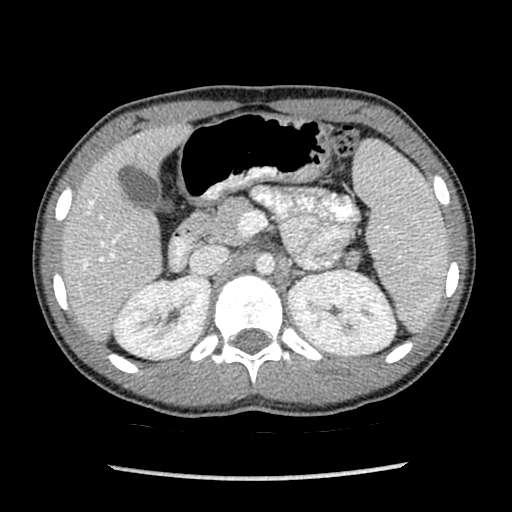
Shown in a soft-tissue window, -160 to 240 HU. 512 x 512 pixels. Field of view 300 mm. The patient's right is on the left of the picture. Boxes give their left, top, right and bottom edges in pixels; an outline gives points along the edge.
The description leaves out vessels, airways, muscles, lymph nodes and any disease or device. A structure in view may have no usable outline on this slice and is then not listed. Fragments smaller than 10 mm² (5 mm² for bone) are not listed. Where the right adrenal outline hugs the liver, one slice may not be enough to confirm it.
Transverse CT slice, male aged 12, IV and oral contrast given.
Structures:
Liver: outline (178, 123) (189, 124) (192, 128) (183, 141) (162, 159) (159, 180) (131, 163) (124, 163) (116, 170) (117, 184) (127, 201) (137, 210) (153, 213) (157, 220) (163, 267) (155, 279) (133, 291) (123, 302) (111, 321) (111, 340) (101, 344) (87, 332) (70, 307) (63, 274) (63, 241) (68, 212) (83, 180) (114, 145) (137, 132). Right kidney: outline (188, 275) (200, 276) (210, 284) (205, 323) (193, 345) (181, 355) (162, 360) (143, 358) (123, 348) (114, 336) (113, 322) (127, 300) (151, 283) (173, 281). Gallbladder at left=117, top=165, right=159, bottom=209. Duodenum: outline (202, 208) (212, 208) (214, 210) (209, 230) (196, 241) (188, 256) (184, 269) (172, 272) (168, 269) (167, 264) (167, 251) (170, 237) (182, 220) (195, 210). Stomach: outline (243, 112) (318, 119) (330, 146) (329, 170) (308, 183) (262, 181) (229, 193) (213, 206) (191, 205) (177, 188) (180, 146) (194, 128). Pancreas at left=207, top=195, right=253, bottom=245; left=343, top=248, right=363, bottom=269. Spinal canal: left=238, top=328, right=267, bottom=353. Small intestine at outline (262, 184) (318, 187) (346, 194) (353, 199) (360, 220) (336, 266) (314, 271) (304, 269) (294, 261) (283, 243) (274, 214) (248, 195) (250, 188). Left kidney: outline (336, 270) (350, 270) (365, 276) (385, 296) (396, 321) (396, 331) (392, 341) (383, 349) (355, 356) (330, 353) (314, 346) (298, 328) (288, 306) (289, 290) (306, 276). Left adrenal gland: left=291, top=268, right=305, bottom=274. Large intestine at left=328, top=123, right=360, bottom=156. Spleen at outline (368, 137) (377, 138) (392, 147) (420, 172) (435, 197) (446, 231) (448, 262) (441, 303) (427, 326) (416, 333) (404, 329) (395, 305) (376, 272) (366, 243) (371, 209) (354, 189) (352, 165) (356, 150). Skeleton: left=53, top=274, right=67, bottom=309; left=55, top=189, right=71, bottom=219; outline (111, 354) (114, 354) (127, 360) (137, 368) (137, 371) (126, 372) (116, 367) (108, 357); outline (212, 335) (214, 335) (217, 338) (217, 343) (212, 351) (200, 360) (191, 359) (190, 355) (195, 347) (205, 338); outline (248, 275) (265, 281) (277, 294) (281, 306) (281, 323) (275, 341) (281, 352) (289, 356) (288, 359) (281, 355) (278, 360) (263, 361) (258, 367) (254, 381) (243, 363) (225, 360) (218, 363) (212, 358) (222, 354) (226, 343) (252, 356) (274, 341) (269, 332) (258, 327) (245, 327) (224, 341) (216, 325) (216, 303) (223, 288) (236, 278); outline (288, 328) (292, 329) (301, 339) (316, 350) (321, 357) (316, 360) (309, 359) (291, 348) (282, 339) (284, 331); left=386, top=343, right=412, bottom=362; left=434, top=176, right=449, bottom=204; left=446, top=262, right=458, bottom=296. Outer skin contour: outline (220, 84) (308, 84) (377, 94) (401, 108) (429, 137) (456, 173) (473, 222) (475, 271) (471, 292) (461, 321) (442, 353) (414, 382) (398, 393) (349, 411) (319, 417) (292, 417) (258, 411) (221, 417) (175, 417) (131, 403) (99, 387) (71, 363) (52, 336) (34, 286) (32, 243) (38, 208) (55, 170) (81, 137) (113, 109) (148, 96).